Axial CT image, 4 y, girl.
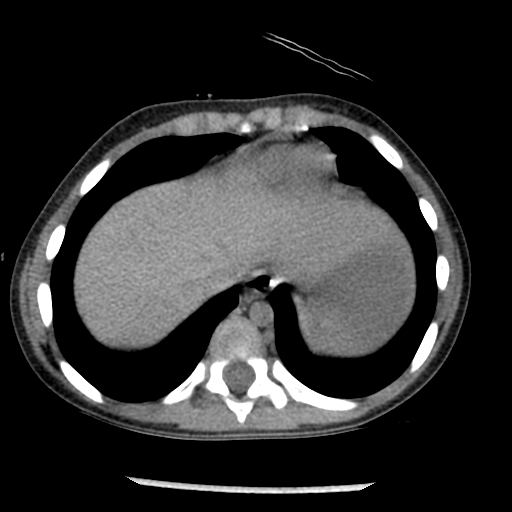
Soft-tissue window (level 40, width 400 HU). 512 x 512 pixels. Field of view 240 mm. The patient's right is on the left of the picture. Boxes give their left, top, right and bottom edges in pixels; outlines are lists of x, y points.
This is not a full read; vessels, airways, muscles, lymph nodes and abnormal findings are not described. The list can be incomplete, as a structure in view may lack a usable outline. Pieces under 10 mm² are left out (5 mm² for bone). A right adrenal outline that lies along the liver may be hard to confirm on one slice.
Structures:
[{"structure": "spinal canal", "location": ["outline (237, 361) (247, 364) (254, 376) (254, 379) (248, 387) (240, 391) (232, 390) (222, 377) (222, 372) (224, 368)"]},
{"structure": "right lung", "location": ["outline (206, 134) (232, 134) (241, 140) (234, 147) (214, 153) (187, 173) (141, 185) (113, 201) (87, 230) (77, 250) (71, 272) (71, 299) (75, 313) (94, 341) (123, 356) (135, 357) (155, 348) (213, 298) (232, 288) (237, 292) (236, 305) (217, 322) (203, 354) (178, 385) (154, 399) (116, 399) (93, 385) (64, 356) (58, 344) (51, 287) (54, 261) (78, 205) (123, 156) (157, 138) (189, 138)"]},
{"structure": "left lung", "location": ["outline (326, 127) (344, 128) (359, 135) (404, 178) (435, 244) (435, 307) (411, 360) (392, 381) (358, 397) (326, 395) (291, 373) (276, 347) (274, 309) (270, 302) (272, 292) (283, 286) (295, 312) (299, 336) (307, 351) (320, 360) (356, 360) (375, 354) (401, 330) (416, 303) (418, 273) (408, 237) (394, 217) (362, 185) (342, 180) (336, 160) (338, 155) (311, 131)"]},
{"structure": "heart", "location": ["outline (304, 140) (321, 142) (333, 158) (334, 177) (327, 187) (291, 185) (245, 167) (220, 169) (227, 160) (254, 146) (271, 142)"]},
{"structure": "esophagus", "location": ["outline (258, 269) (266, 269) (275, 273) (278, 277) (278, 282) (267, 295) (257, 298) (250, 297) (243, 292) (242, 282) (249, 273)"]},
{"structure": "liver", "location": ["outline (241, 170) (292, 188) (359, 197) (383, 211) (405, 241) (375, 243) (308, 279) (295, 279) (264, 266) (255, 266) (205, 299) (159, 340) (144, 347) (123, 348) (98, 338) (82, 319) (75, 296) (78, 257) (97, 222) (118, 201) (143, 188) (205, 174)"]},
{"structure": "stomach", "location": ["outline (384, 243) (405, 244) (413, 256) (415, 293) (401, 326) (385, 343) (363, 355) (343, 357) (310, 351) (298, 324) (293, 291) (295, 284) (319, 278) (353, 256)"]},
{"structure": "skeleton", "location": ["outline (41, 284) (47, 285) (49, 288) (51, 299) (51, 319) (47, 325) (43, 322) (37, 300) (37, 291)", "left=46, top=226, right=64, bottom=259", "outline (62, 362) (68, 364) (91, 385) (99, 393) (101, 400) (96, 401) (88, 397) (73, 385) (62, 370)", "left=80, top=161, right=108, bottom=193", "outline (200, 363) (204, 366) (203, 378) (194, 385) (190, 393) (185, 398) (171, 403) (166, 403) (164, 401) (167, 396) (182, 384) (192, 374)", "outline (222, 361) (226, 362) (222, 368) (222, 379) (228, 389) (228, 394) (226, 396) (217, 392) (213, 392) (206, 386) (210, 378) (210, 368) (212, 364) (215, 362)", "left=226, top=398, right=251, bottom=422", "left=242, top=124, right=249, bottom=131", "outline (251, 358) (260, 358) (265, 361) (267, 366) (266, 376) (270, 381) (278, 386) (285, 395) (286, 401) (282, 407) (276, 407) (268, 395) (259, 395) (253, 398) (248, 395) (248, 390) (256, 378) (255, 371) (248, 362) (248, 360)", "outline (276, 361) (280, 363) (295, 379) (314, 392) (329, 398) (351, 402) (354, 405) (351, 408) (345, 410) (330, 410) (296, 400) (293, 398) (285, 386) (275, 377) (273, 373) (273, 366)", "left=372, top=136, right=401, bottom=167", "outline (433, 323) (437, 327) (437, 332) (433, 345) (423, 362) (416, 369) (412, 370) (414, 357) (426, 332)", "left=420, top=199, right=437, bottom=229", "left=436, top=256, right=449, bottom=289"]},
{"structure": "outer skin contour", "location": ["outline (298, 92) (341, 98) (378, 116) (425, 165) (457, 217) (469, 254) (471, 283) (459, 332) (435, 374) (408, 399) (356, 429) (295, 439) (198, 441) (160, 437) (107, 423) (79, 411) (59, 397) (34, 372) (18, 342) (10, 313) (10, 282) (16, 256) (28, 231) (70, 169) (109, 128) (147, 106) (205, 98) (255, 99)"]}]